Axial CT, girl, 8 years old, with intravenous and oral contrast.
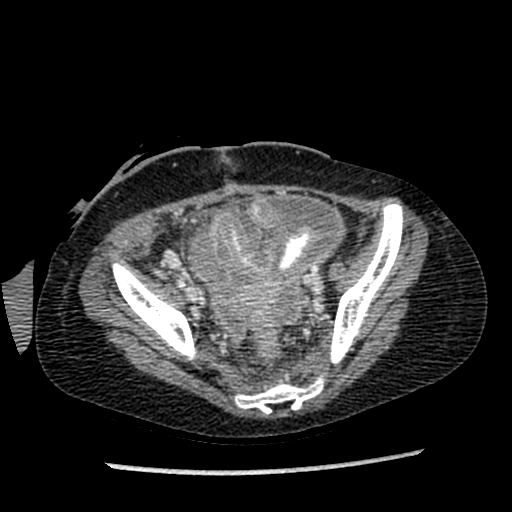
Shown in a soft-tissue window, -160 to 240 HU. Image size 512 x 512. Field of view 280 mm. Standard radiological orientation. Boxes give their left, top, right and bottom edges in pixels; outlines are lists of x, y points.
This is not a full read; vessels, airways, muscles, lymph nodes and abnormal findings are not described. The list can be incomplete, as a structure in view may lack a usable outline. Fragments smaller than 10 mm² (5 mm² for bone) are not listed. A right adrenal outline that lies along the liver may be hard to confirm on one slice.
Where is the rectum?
At left=249, top=311, right=280, bottom=358; 3.1 cm².
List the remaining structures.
Bones: outline (114, 264) (123, 266) (148, 291) (164, 303) (172, 304) (171, 306) (185, 317) (194, 347) (193, 356) (190, 359) (188, 355) (171, 346) (131, 308) (118, 287) (114, 276); outline (316, 382) (321, 383) (321, 390) (314, 396) (305, 399) (298, 409) (292, 409) (292, 405) (296, 400) (294, 398) (284, 399) (281, 401) (266, 402) (264, 405) (271, 410) (269, 413) (266, 413) (255, 406) (245, 408) (241, 407) (236, 402) (236, 396) (238, 395) (255, 396) (283, 384) (296, 388) (306, 388); outline (390, 204) (397, 204) (402, 216) (397, 254) (388, 274) (368, 304) (366, 315) (362, 318) (357, 333) (341, 358) (335, 362) (331, 356) (331, 345) (340, 299) (357, 283) (374, 258) (383, 229) (383, 209)
Skin surface: outline (258, 141) (290, 142) (314, 148) (339, 160) (396, 176) (433, 200) (470, 245) (485, 281) (485, 323) (471, 354) (439, 381) (389, 403) (322, 427) (256, 439) (226, 439) (177, 431) (81, 401) (60, 390) (48, 378) (36, 356) (16, 340) (1, 299) (2, 285) (26, 270) (40, 273) (66, 236) (77, 205) (95, 194) (129, 161) (184, 146) (223, 146)